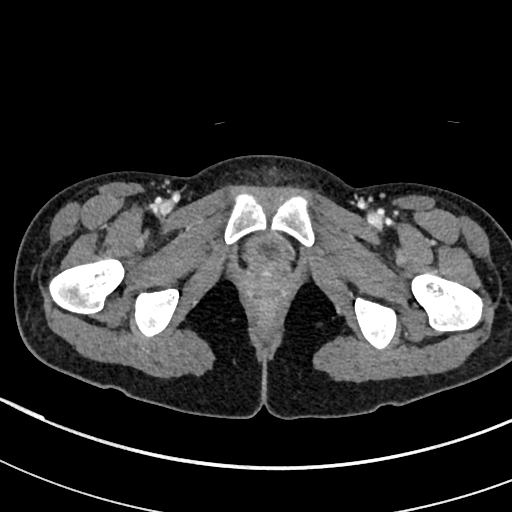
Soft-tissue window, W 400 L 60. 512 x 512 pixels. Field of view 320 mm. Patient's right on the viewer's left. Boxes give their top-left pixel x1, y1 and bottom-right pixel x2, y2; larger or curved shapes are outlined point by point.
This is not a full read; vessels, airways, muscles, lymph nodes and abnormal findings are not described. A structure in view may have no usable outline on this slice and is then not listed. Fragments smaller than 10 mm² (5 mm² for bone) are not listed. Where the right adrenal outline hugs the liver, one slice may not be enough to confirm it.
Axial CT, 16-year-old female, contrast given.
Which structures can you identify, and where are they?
Right proximal femur at outline [112, 259, 121, 263, 124, 275, 120, 283, 105, 297, 103, 307, 100, 310, 92, 313, 79, 313, 63, 308, 53, 299, 50, 292, 50, 283, 55, 276, 69, 268]; 11.2 cm². Urinary bladder: outline [260, 231, 276, 232, 283, 236, 290, 244, 292, 248, 291, 262, 283, 271, 273, 273, 257, 271, 252, 269, 241, 258, 240, 250, 242, 242, 249, 235]; 7.1 cm². Rectum: outline [262, 295, 272, 296, 276, 298, 279, 302, 275, 326, 271, 331, 264, 330, 259, 326, 254, 318, 252, 311, 253, 301, 257, 297]; 3.1 cm². Left proximal femur: outline [420, 274, 431, 274, 473, 291, 482, 302, 481, 313, 476, 323, 462, 330, 437, 330, 433, 328, 429, 324, 428, 313, 416, 299, 411, 289, 413, 278]; 11.3 cm². The other bones are at outline [167, 289, 175, 289, 178, 292, 178, 300, 172, 316, 167, 325, 160, 332, 152, 336, 146, 336, 140, 330, 135, 320, 136, 300, 141, 293, 159, 292]; outline [241, 194, 247, 194, 251, 196, 255, 202, 261, 207, 265, 217, 265, 227, 263, 229, 252, 230, 242, 235, 232, 243, 228, 244, 226, 243, 224, 238, 225, 231, 236, 204, 236, 198]; outline [293, 197, 301, 197, 306, 202, 305, 209, 314, 237, 314, 241, 310, 246, 303, 244, 296, 237, 286, 231, 280, 229, 272, 229, 273, 219, 278, 209]; outline [357, 298, 387, 307, 395, 314, 395, 331, 386, 346, 377, 348, 365, 338, 356, 317, 354, 305]. Skin surface: outline [250, 154, 273, 154, 304, 160, 359, 187, 390, 182, 434, 186, 458, 194, 482, 208, 511, 238, 510, 364, 466, 385, 414, 403, 384, 407, 362, 415, 281, 419, 260, 412, 243, 419, 221, 419, 165, 409, 117, 391, 89, 385, 49, 367, 26, 346, 14, 312, 14, 266, 26, 229, 53, 196, 73, 184, 109, 172, 135, 170, 179, 177, 229, 158].